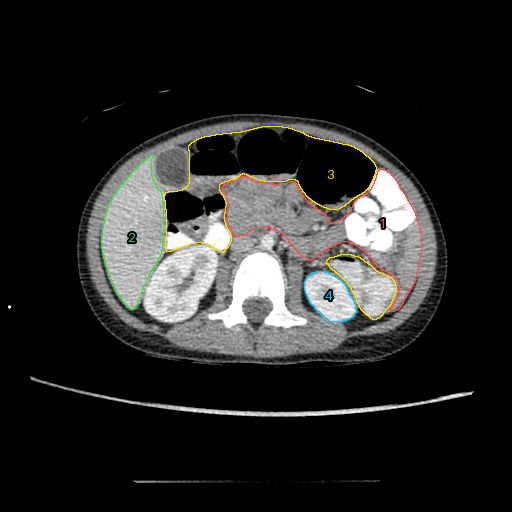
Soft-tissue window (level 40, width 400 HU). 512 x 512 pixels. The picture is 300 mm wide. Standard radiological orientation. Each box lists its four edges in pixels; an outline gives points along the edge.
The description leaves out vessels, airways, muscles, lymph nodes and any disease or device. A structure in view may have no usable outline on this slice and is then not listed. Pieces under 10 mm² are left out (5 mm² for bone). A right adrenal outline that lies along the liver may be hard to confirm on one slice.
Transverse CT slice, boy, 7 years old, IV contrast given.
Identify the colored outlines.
1: small intestine
2: liver
3: large intestine
4: left kidney
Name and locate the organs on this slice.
The liver is at outline (150, 155) (153, 155) (152, 178) (162, 194) (162, 250) (139, 301) (130, 309) (119, 297) (110, 279) (101, 248) (102, 228) (113, 195) (130, 173). Gallbladder: left=154, top=147, right=188, bottom=189. The small intestine is at outline (379, 169) (386, 170) (397, 181) (415, 212) (421, 233) (421, 253) (415, 280) (401, 306) (394, 311) (389, 309) (398, 293) (396, 278) (378, 267) (356, 245) (342, 241) (308, 259) (272, 227) (256, 227) (238, 236) (228, 226) (228, 203) (222, 186) (242, 176) (271, 184) (295, 182) (306, 200) (323, 212) (331, 223) (341, 219) (354, 201) (371, 188). The large intestine is at outline (261, 126) (288, 127) (315, 138) (354, 146) (376, 166) (369, 187) (344, 206) (329, 209) (308, 198) (294, 179) (264, 181) (243, 173) (219, 185) (226, 202) (224, 220) (231, 234) (228, 247) (220, 251) (206, 243) (195, 242) (166, 251) (164, 194) (181, 190) (189, 182) (188, 145) (204, 136); outline (340, 254) (358, 256) (377, 271) (388, 275) (394, 280) (396, 285) (395, 294) (391, 304) (380, 317) (372, 319) (366, 315) (360, 309) (348, 284) (326, 263) (329, 257). Right kidney at outline (195, 245) (207, 246) (217, 255) (217, 267) (210, 286) (201, 296) (196, 311) (188, 318) (175, 323) (165, 323) (155, 319) (146, 311) (143, 304) (144, 294) (152, 274) (165, 258). Left kidney at left=304, top=271, right=356, bottom=321. The bones are at outline (252, 255) (265, 256) (278, 263) (284, 284) (284, 305) (292, 315) (304, 318) (305, 323) (289, 327) (265, 323) (265, 319) (273, 309) (273, 304) (267, 296) (259, 295) (248, 296) (242, 302) (242, 311) (246, 317) (244, 323) (237, 323) (228, 327) (222, 319) (211, 319) (209, 317) (209, 315) (222, 312) (230, 306) (233, 299) (233, 283) (236, 272) (242, 261) (246, 261). The skin surface is at outline (242, 113) (312, 118) (339, 124) (388, 150) (421, 184) (443, 231) (447, 268) (441, 298) (433, 316) (405, 348) (383, 359) (362, 363) (318, 362) (281, 367) (194, 363) (142, 353) (117, 339) (96, 317) (80, 281) (77, 237) (82, 212) (98, 182) (121, 157) (154, 136) (198, 120).